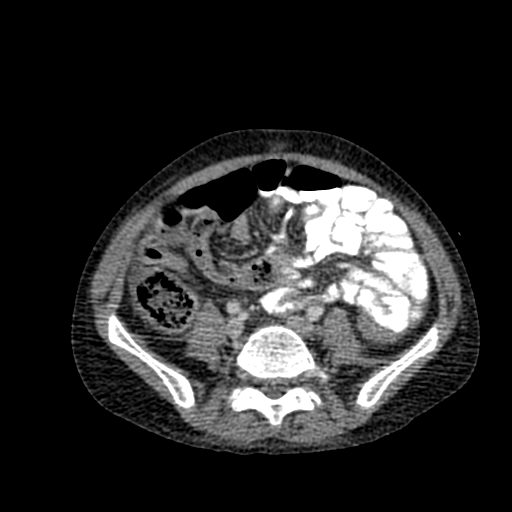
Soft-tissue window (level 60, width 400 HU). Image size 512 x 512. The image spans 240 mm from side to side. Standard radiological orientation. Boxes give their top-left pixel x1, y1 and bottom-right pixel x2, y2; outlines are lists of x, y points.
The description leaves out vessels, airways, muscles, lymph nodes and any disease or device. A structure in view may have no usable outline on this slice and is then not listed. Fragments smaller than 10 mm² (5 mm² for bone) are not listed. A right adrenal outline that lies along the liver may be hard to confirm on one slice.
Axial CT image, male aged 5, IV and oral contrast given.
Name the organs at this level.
Large intestine and small intestine.
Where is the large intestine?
Outline [150, 267, 171, 271, 196, 295, 199, 301, 197, 315, 187, 330, 178, 334, 160, 333, 145, 325, 138, 317, 130, 300, 128, 289, 132, 280, 140, 272]; outline [278, 156, 327, 168, 341, 178, 342, 184, 315, 190, 287, 185, 260, 189, 234, 219, 229, 221, 217, 215, 219, 222, 209, 238, 212, 256, 227, 265, 261, 257, 274, 259, 276, 282, 271, 288, 248, 290, 226, 285, 208, 277, 193, 263, 188, 252, 188, 235, 194, 218, 208, 208, 207, 205, 187, 219, 182, 241, 170, 241, 156, 232, 156, 212, 177, 193]; outline [359, 316, 366, 317, 380, 326, 383, 326, 391, 330, 395, 334, 396, 339, 389, 344, 376, 344, 366, 341, 361, 336, 356, 326, 356, 319]; 29.8 cm².
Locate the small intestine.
Outline [145, 235, 161, 238, 181, 246, 184, 249, 186, 256, 185, 267, 183, 270, 176, 271, 161, 264, 152, 263, 143, 259, 138, 254, 137, 243, 139, 239]; outline [347, 183, 365, 186, 389, 200, 403, 215, 421, 247, 429, 281, 428, 311, 408, 333, 390, 329, 374, 320, 366, 309, 346, 301, 291, 313, 268, 311, 260, 305, 260, 299, 278, 282, 279, 260, 263, 255, 228, 262, 218, 257, 212, 248, 215, 233, 241, 216, 260, 192, 325, 192]; 48.9 cm².
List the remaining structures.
- Bones: outline [112, 315, 142, 350, 187, 380, 193, 393, 194, 400, 192, 405, 184, 407, 176, 403, 162, 378, 150, 365, 137, 355, 110, 341, 108, 337, 108, 320]; outline [245, 388, 257, 390, 266, 397, 274, 400, 280, 398, 289, 390, 301, 388, 306, 392, 313, 392, 319, 398, 320, 402, 318, 403, 312, 399, 312, 409, 292, 410, 286, 413, 279, 423, 273, 424, 262, 412, 255, 408, 246, 408, 239, 411, 233, 408, 233, 400, 231, 396, 234, 390, 243, 390]; outline [270, 326, 287, 328, 300, 338, 310, 354, 313, 364, 321, 371, 318, 376, 312, 376, 308, 370, 304, 370, 291, 377, 279, 375, 276, 377, 258, 377, 238, 364, 237, 358, 249, 338, 262, 328]; outline [434, 327, 437, 330, 438, 337, 435, 347, 406, 366, 386, 386, 372, 405, 368, 407, 360, 405, 357, 400, 365, 383, 376, 374, 403, 357]
- Skin surface: outline [258, 128, 325, 132, 349, 140, 378, 157, 404, 178, 430, 206, 453, 240, 467, 271, 479, 322, 479, 349, 470, 376, 456, 392, 425, 415, 374, 441, 343, 449, 296, 454, 235, 454, 193, 447, 156, 435, 108, 411, 88, 391, 76, 367, 71, 328, 78, 283, 92, 248, 117, 210, 147, 180, 192, 147, 219, 134]